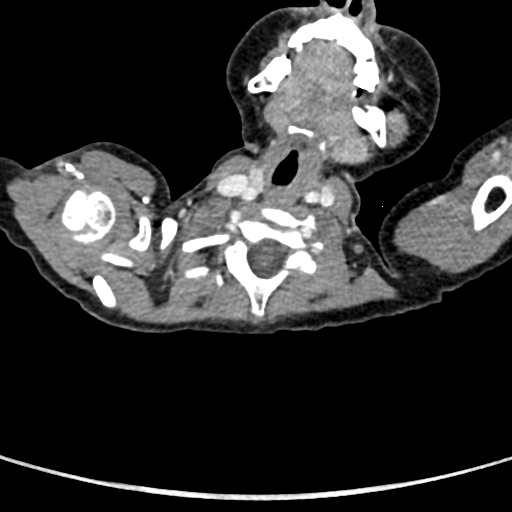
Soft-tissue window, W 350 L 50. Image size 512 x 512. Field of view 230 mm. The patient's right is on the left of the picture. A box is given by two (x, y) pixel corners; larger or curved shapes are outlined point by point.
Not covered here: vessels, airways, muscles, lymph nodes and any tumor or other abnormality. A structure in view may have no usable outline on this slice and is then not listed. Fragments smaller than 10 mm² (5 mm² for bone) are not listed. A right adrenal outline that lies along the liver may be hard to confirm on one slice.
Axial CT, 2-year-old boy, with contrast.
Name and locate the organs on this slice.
| Organ or tissue | Where |
|---|---|
| Spinal canal | (249, 241)-(286, 277) |
| Esophagus | outline (308, 151) (317, 152) (320, 156) (320, 167) (313, 184) (294, 203) (287, 207) (273, 207) (264, 203) (264, 195) (269, 189) (285, 189) (295, 181) (300, 171) (301, 155) |
| Bones | (63, 192)-(113, 241); (94, 277)-(114, 305); (106, 254)-(127, 265); (131, 219)-(149, 249); (162, 219)-(176, 244); (184, 235)-(225, 251); (189, 268)-(204, 276); outline (238, 242) (243, 243) (245, 246) (245, 257) (247, 264) (254, 275) (262, 279) (268, 279) (282, 272) (284, 274) (280, 282) (268, 295) (263, 309) (259, 313) (254, 311) (247, 290) (231, 272) (226, 261) (227, 249); outline (267, 209) (280, 210) (298, 221) (309, 218) (312, 220) (312, 226) (302, 237) (303, 250) (314, 264) (312, 271) (308, 272) (296, 267) (288, 267) (288, 259) (294, 252) (290, 246) (270, 237) (253, 241) (244, 235) (241, 229) (241, 225) (244, 222) (257, 222) (278, 231) (286, 231) (288, 229) (284, 225) (269, 219) (265, 215); outline (281, 56) (285, 57) (288, 60) (290, 69) (281, 79) (277, 86) (271, 91) (252, 91) (248, 86) (250, 81) (259, 74) (271, 61); outline (337, 14) (351, 20) (372, 47) (378, 79) (375, 86) (370, 90) (359, 87) (355, 83) (355, 56) (335, 40) (315, 37) (306, 41) (298, 48) (290, 45) (291, 37) (301, 27); (353, 107)-(385, 144); (472, 176)-(511, 228) |
| Skin surface | outline (317, 0) (327, 0) (335, 6) (341, 6) (344, 0) (353, 0) (350, 6) (352, 14) (358, 12) (360, 0) (372, 1) (387, 23) (423, 45) (435, 64) (439, 78) (439, 106) (429, 136) (408, 159) (366, 182) (360, 198) (363, 223) (369, 228) (374, 227) (405, 193) (440, 175) (470, 142) (510, 120) (510, 262) (427, 307) (352, 325) (267, 334) (145, 333) (110, 325) (89, 314) (52, 286) (20, 249) (1, 236) (1, 156) (23, 163) (38, 163) (88, 144) (108, 142) (144, 157) (177, 189) (196, 183) (235, 144) (239, 135) (238, 116) (226, 77) (234, 48) (246, 31) (265, 14) (289, 4) |